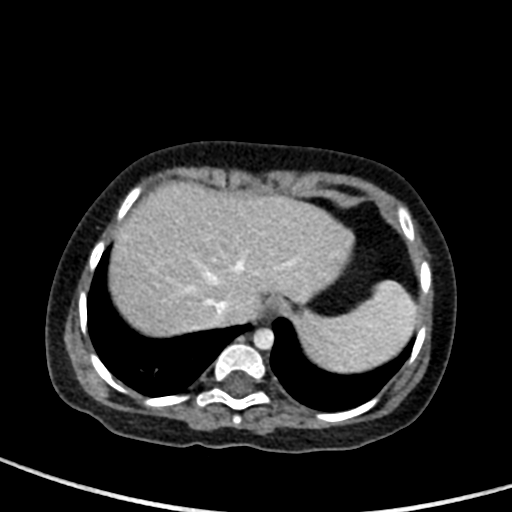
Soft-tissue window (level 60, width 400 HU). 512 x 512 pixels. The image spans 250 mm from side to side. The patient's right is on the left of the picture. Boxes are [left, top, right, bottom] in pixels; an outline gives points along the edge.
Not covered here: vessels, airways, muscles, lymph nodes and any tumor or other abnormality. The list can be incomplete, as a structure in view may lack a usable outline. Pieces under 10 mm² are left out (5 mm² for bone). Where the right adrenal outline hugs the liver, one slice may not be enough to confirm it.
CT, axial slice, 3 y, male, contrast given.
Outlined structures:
Right lung: outline 102,262 101,292 107,307 127,329 143,338 172,340 235,326 244,326 245,329 232,338 184,388 167,395 142,393 106,366 90,336 88,296. The liver is at outline 182,181 223,193 279,194 318,208 351,232 354,238 351,257 332,281 303,303 296,303 279,292 271,292 261,299 252,320 164,336 140,331 123,315 110,292 109,269 114,244 126,220 151,194. Spinal canal at outline 234,371 243,371 247,373 253,382 253,389 242,398 235,398 231,396 224,389 223,386 226,378. The esophagus is at outline 271,294 277,294 280,303 279,310 270,323 263,325 257,319 258,309 263,300. Left lung: outline 279,318 289,322 302,356 313,366 331,374 366,374 385,366 404,353 405,358 393,375 366,401 336,410 310,407 286,390 270,364 275,339 273,324. Spleen at outline 386,280 402,286 417,310 402,347 381,363 351,372 335,371 311,359 297,326 298,318 303,314 322,317 347,314 368,301 373,288. The bones are at [79, 293, 86, 331]; [90, 243, 103, 268]; outline 93,355 104,366 109,373 111,379 124,391 121,391 109,384 97,372 91,359; [118, 189, 139, 217]; [146, 396, 185, 406]; outline 214,389 218,389 226,393 230,397 238,400 251,394 257,394 260,392 264,394 268,400 266,402 253,403 241,409 233,408 223,401 210,401 203,405 200,405 197,402 197,399 200,395 205,395; outline 234,345 246,346 258,354 261,359 261,364 263,366 263,372 258,378 254,377 241,368 235,368 230,370 221,379 218,379 216,377 216,364 220,356 224,351; [234, 417, 239, 421]; outline 372,400 375,400 375,402 368,409 357,415 343,420 327,421 318,417 321,414 337,414 346,412 355,409; [399, 209, 413, 239]; [410, 328, 424, 361]; [420, 262, 430, 291]. Skin surface: outline 203,140 302,145 355,154 391,168 421,197 441,230 451,256 456,283 456,319 449,359 437,389 422,412 407,426 359,448 311,454 269,453 243,447 165,447 122,439 71,407 57,393 46,361 46,310 54,274 70,236 99,194 131,163 156,150.